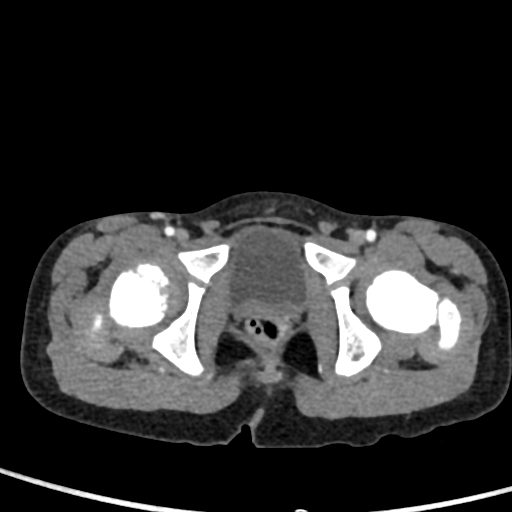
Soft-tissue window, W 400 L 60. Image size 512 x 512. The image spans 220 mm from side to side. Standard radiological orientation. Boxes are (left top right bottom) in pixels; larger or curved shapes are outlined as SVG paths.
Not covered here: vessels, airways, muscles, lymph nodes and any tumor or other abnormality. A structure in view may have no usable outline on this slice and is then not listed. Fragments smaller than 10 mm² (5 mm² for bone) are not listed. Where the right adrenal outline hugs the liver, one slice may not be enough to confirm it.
CT, axial slice, boy, 5 years old, contrast given.
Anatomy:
The bladder is at outline M258 226L288 232L295 238L308 281L309 296L303 307L280 308L257 301H248L236 310L230 307L227 280L236 245L245 232Z. The rectum is at (244 315 286 349). The head of the right femur is at (93 314 102 332); outline M137 265L154 266L163 272L169 285V302L165 315L158 322L145 326H126L112 318L109 312V301L115 280L126 270Z. The upper left femur is at outline M393 270L410 274L436 292L439 301L446 297L453 302L459 312L460 323L452 347L442 349L438 346L441 336L438 324H431L420 331L404 332L384 327L372 318L366 305L368 288L377 276Z. Remaining bones: outline M190 282L204 289L197 309L193 334L195 353L202 367V370L197 375L183 371L152 346L154 337L166 329L186 310L189 298L188 284Z; outline M222 244H225L228 247L227 259L225 263L211 275L206 283L192 275L178 257L181 252L202 250Z; outline M308 242L314 243L347 258L353 259L355 263L342 278L329 284L325 276L315 270L309 264L306 258L304 246Z; outline M341 286L348 289L349 306L352 313L376 335L380 342V349L369 364L349 376L339 374L335 370L339 353L340 332L335 300L331 292Z. Body surface (skin): outline M252 191L296 194L355 213L430 218L462 228L479 239L510 281V394L477 418L424 435L392 438L364 446L313 449H269L243 439L216 446L155 441L78 423L49 411L37 402L26 387L21 370L24 311L38 262L58 236L79 223L101 216L135 211L184 212Z.